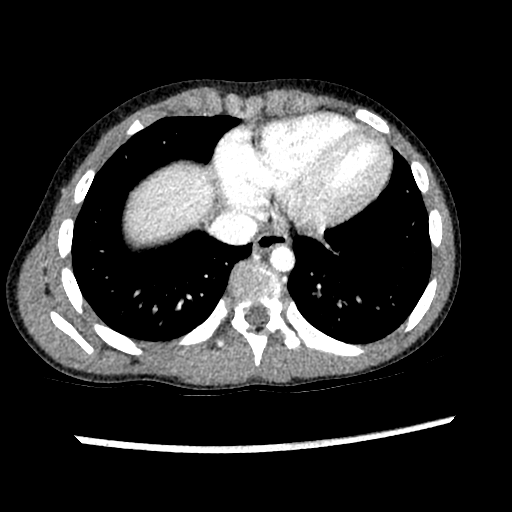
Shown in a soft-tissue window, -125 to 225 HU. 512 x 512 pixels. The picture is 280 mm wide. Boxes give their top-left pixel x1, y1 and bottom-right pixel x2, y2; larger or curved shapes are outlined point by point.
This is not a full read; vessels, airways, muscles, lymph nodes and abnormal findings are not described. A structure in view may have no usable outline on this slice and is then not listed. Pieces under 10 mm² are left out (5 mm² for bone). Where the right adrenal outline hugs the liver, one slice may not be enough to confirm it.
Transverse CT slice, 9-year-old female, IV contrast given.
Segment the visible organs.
Spinal canal: x1=244 y1=304 x2=270 y2=327. The right lung is at outline [215, 116, 229, 116, 236, 119, 236, 123, 221, 134, 208, 159, 176, 155, 152, 167, 127, 190, 117, 219, 119, 243, 131, 260, 142, 264, 164, 254, 191, 234, 228, 246, 248, 245, 251, 249, 231, 265, 225, 287, 210, 313, 188, 331, 172, 337, 154, 335, 165, 317, 160, 316, 156, 302, 150, 311, 150, 317, 159, 320, 155, 327, 141, 335, 119, 331, 96, 312, 84, 296, 74, 273, 74, 227, 86, 195, 102, 167, 137, 133, 163, 118] with a hole [137, 287, 141, 287, 142, 292, 132, 299, 131, 294] with a hole [186, 291, 194, 302, 187, 300, 183, 310, 175, 314, 171, 307]; 55.5 cm². Left lung at outline [396, 153, 411, 171, 427, 217, 427, 282, 405, 318, 388, 333, 370, 341, 363, 336, 358, 341, 338, 339, 312, 324, 290, 293, 288, 281, 296, 266, 294, 241, 296, 238, 314, 240, 339, 257, 343, 251, 330, 244, 326, 231, 353, 220, 378, 200, 390, 183] with a hole [319, 281, 322, 283, 322, 297, 318, 301, 310, 293] with a hole [356, 293, 362, 296, 363, 307, 355, 302, 353, 296] with a hole [338, 297, 346, 299, 350, 306, 339, 310, 335, 306]; 45.6 cm². The heart is at outline [320, 111, 337, 111, 371, 128, 389, 144, 391, 173, 373, 200, 341, 223, 306, 234, 266, 223, 243, 211, 216, 207, 218, 186, 208, 166, 226, 132, 248, 121]; 51.1 cm². Esophagus: x1=253 y1=231 x2=289 y2=254; 1.8 cm². Liver at outline [182, 162, 196, 164, 212, 176, 216, 186, 213, 209, 196, 225, 177, 235, 155, 243, 133, 245, 125, 229, 130, 194, 149, 175]; 16.7 cm². Bones at outline [53, 312, 62, 317, 75, 329, 92, 348, 91, 352, 86, 351, 73, 338, 61, 330, 53, 322, 50, 315]; x1=53 y1=220 x2=73 y2=255; x1=62 y1=272 x2=81 y2=311; outline [88, 171, 91, 171, 93, 174, 92, 180, 83, 198, 80, 201, 76, 201, 74, 199, 74, 192, 76, 186, 81, 178]; outline [97, 325, 109, 328, 128, 338, 138, 348, 139, 352, 127, 353, 110, 345, 103, 340, 96, 332, 95, 326]; x1=129 y1=121 x2=141 y2=133; outline [220, 302, 223, 302, 226, 312, 212, 333, 202, 341, 190, 344, 183, 343, 183, 339, 190, 332, 202, 324, 212, 314]; outline [243, 302, 249, 302, 249, 304, 243, 309, 243, 317, 248, 324, 247, 331, 259, 336, 264, 336, 266, 339, 265, 346, 261, 354, 261, 358, 257, 363, 254, 359, 254, 354, 250, 344, 246, 338, 232, 324, 236, 307]; outline [263, 269, 270, 271, 277, 280, 279, 285, 278, 300, 281, 304, 280, 316, 289, 329, 294, 332, 296, 331, 287, 317, 288, 307, 292, 303, 311, 326, 335, 340, 358, 348, 360, 352, 356, 355, 339, 355, 309, 347, 302, 340, 297, 346, 289, 347, 285, 341, 285, 334, 280, 329, 270, 330, 267, 327, 270, 314, 268, 308, 261, 301, 265, 290, 265, 286, 260, 280, 260, 274]; outline [360, 110, 365, 110, 380, 118, 387, 126, 387, 130, 380, 131, 360, 119, 357, 116, 357, 113]; outline [432, 281, 435, 282, 435, 293, 431, 303, 420, 320, 409, 329, 407, 326, 410, 315, 424, 291]; x1=412 y1=162 x2=428 y2=190; x1=429 y1=210 x2=441 y2=245. Skin surface at outline [283, 78, 321, 80, 364, 94, 405, 124, 435, 161, 453, 199, 461, 247, 455, 295, 435, 332, 411, 354, 377, 371, 288, 387, 254, 385, 203, 391, 149, 381, 94, 383, 70, 377, 51, 367, 16, 328, 6, 302, 5, 282, 12, 260, 48, 186, 73, 144, 108, 112, 160, 86, 198, 79, 251, 82].